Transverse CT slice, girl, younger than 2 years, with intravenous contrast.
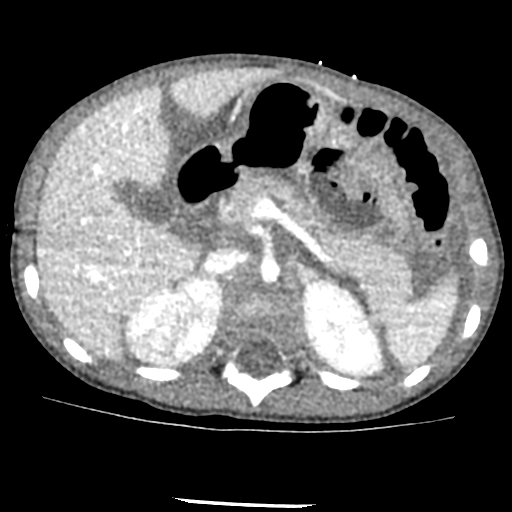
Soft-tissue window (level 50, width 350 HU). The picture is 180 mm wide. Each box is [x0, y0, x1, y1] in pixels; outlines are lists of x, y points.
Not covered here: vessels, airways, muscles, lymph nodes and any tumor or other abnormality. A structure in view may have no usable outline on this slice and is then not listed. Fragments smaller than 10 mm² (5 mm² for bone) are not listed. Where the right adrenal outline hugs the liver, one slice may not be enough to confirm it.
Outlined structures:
Liver at outline 148,86 157,86 161,92 160,117 168,135 167,180 163,185 138,189 133,195 132,209 146,227 165,230 197,247 199,258 185,277 154,287 134,303 122,325 122,342 127,355 123,359 108,359 95,355 77,341 59,323 48,305 36,257 37,213 48,170 74,127 100,106; outline 244,66 275,68 278,73 251,84 208,123 201,122 170,95 170,84 186,74. Right kidney: outline 200,275 213,277 222,294 217,327 210,342 193,359 174,367 152,365 135,358 128,351 124,338 126,321 135,305 161,286. Gallbladder: [134, 188, 175, 227]. Duodenum: outline 211,140 219,140 225,145 231,163 244,174 244,177 231,190 214,197 203,209 186,209 178,203 173,193 172,174 178,160 185,152. The stomach is at outline 277,80 299,82 321,95 327,112 327,131 292,170 247,176 232,161 228,143 231,136 244,127 254,93 263,85. The pancreas is at outline 258,175 277,176 289,182 331,234 384,247 407,263 411,288 406,302 389,322 380,328 374,326 366,287 332,270 331,255 284,210 278,198 266,195 257,201 251,227 245,228 236,222 231,208 232,195 241,183. Spinal canal: [242, 342, 273, 371]. Small intestine at outline 332,126 372,146 388,163 401,192 417,246 413,258 372,241 334,233 322,222 299,187 288,178 326,138. Left adrenal gland at [299, 268, 316, 284]. The left kidney is at outline 316,279 328,280 342,287 363,306 383,351 384,366 377,374 353,377 341,373 330,367 310,344 302,315 302,296 306,286. Large intestine: outline 331,100 387,110 413,122 425,132 453,191 451,222 440,255 429,257 421,251 404,195 390,163 375,146 350,135 333,122 329,111. Spleen at outline 454,268 458,272 459,291 453,316 445,333 423,363 413,369 402,367 393,359 388,348 387,327 412,301 426,293 444,273. The bones are at [24, 265, 39, 297]; [64, 338, 91, 362]; [137, 367, 178, 380]; outline 230,362 233,364 239,373 246,374 257,380 263,379 275,373 280,374 285,370 289,373 288,375 291,380 284,386 272,389 256,405 254,405 245,392 231,384 224,376 226,366; [319, 371, 358, 390]; [404, 365, 429, 386]; [463, 305, 480, 337]; [469, 239, 487, 265]. The skin surface is at outline 224,52 267,54 312,62 393,90 442,119 471,151 499,229 506,259 505,276 490,324 471,357 444,385 407,409 372,421 323,426 168,413 107,393 82,381 44,348 24,319 10,276 12,217 20,176 42,134 73,104 126,74 168,60.